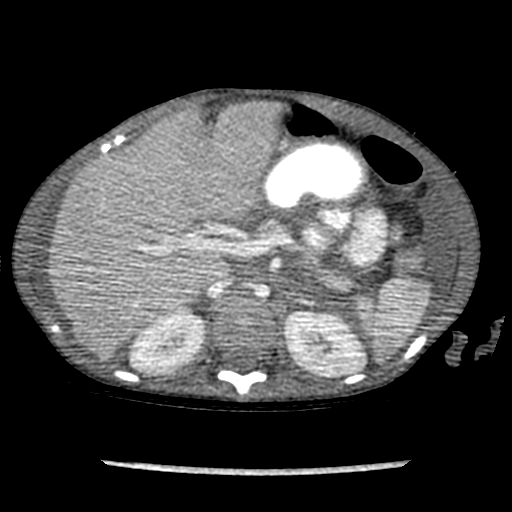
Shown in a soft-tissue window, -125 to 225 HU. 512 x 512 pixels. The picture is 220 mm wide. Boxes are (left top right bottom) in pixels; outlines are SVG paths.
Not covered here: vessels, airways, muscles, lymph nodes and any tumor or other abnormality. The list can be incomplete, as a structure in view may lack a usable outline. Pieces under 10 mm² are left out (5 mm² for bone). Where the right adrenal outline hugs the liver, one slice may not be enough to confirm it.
Axial CT image, boy, 2 years old, IV and oral contrast given.
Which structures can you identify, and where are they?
The liver is at outline M256 99L277 100L286 106L278 122L279 143L260 181L263 207L259 216L253 220L211 217L139 246L142 252L154 257L177 250H218L227 259L228 273L208 286L193 302L173 305L154 315L109 361L95 359L80 345L54 300L49 282L51 240L67 185L86 164L125 146L176 110L202 107L207 124L211 126L225 106Z; 65.1 cm². The right kidney is at outline M182 305H186L203 318L205 336L200 348L185 366L172 375L151 376L138 373L128 360V349L133 338L147 323Z; 7.3 cm². The spinal canal is at (226 346 260 373). The pancreas is at (254 216 279 238); outline M298 244L304 245L323 266L340 272L353 279L357 283L356 287L351 292L344 293L329 289L321 284L300 264L295 251V247Z; 2.9 cm². The stomach is at outline M305 140L338 141L351 146L360 155L368 171L367 184L362 192L354 199L336 205L323 204L306 196L293 209L269 206L263 197V181L268 168L281 153Z; 10.6 cm². Large intestine at (280 102 339 139); (359 133 425 187); (391 241 426 276); 9.4 cm². Left kidney: outline M295 310L331 313L346 322L366 351V367L358 373L336 378L312 375L298 367L288 352L283 333L287 316Z; 8.2 cm². Small intestine at outline M370 191L376 194L385 213L405 228L406 237L391 248L380 263L368 269L350 267L335 259L320 260L302 239L300 228L303 220L316 206H346Z; 10.0 cm². Spleen: outline M391 278H418L431 283L432 287L427 308L409 340L392 359L379 365L373 361L355 320L351 298L355 293L374 296L380 291L382 284Z; 8.4 cm². Bones: (116 371 137 381); outline M224 370L234 372L241 376L247 375L252 372H259L264 374L265 378L262 381L253 382L248 387L246 392L240 393L231 382L224 379H220L218 377L219 373Z; (405 336 425 358). The skin surface is at outline M210 88H275L355 102L382 114L410 134L434 154L465 189L475 211L481 244L475 284L463 312L393 383L356 395L301 400H220L141 393L101 383L73 369L24 306L12 277L10 250L22 211L40 183L73 152L129 116L171 98Z.